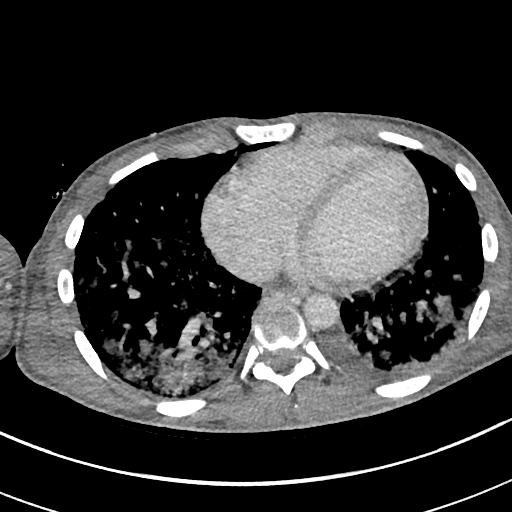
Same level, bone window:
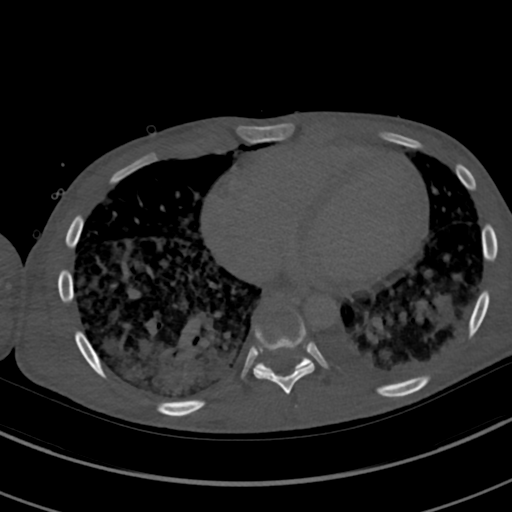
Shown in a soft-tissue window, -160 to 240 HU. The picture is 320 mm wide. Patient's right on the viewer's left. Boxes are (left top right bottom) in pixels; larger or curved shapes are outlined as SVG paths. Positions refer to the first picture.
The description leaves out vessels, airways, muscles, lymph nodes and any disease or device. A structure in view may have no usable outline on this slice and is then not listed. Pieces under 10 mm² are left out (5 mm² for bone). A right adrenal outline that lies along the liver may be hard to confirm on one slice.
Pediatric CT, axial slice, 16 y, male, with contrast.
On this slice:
- Right lung: outline M231 150L236 159L203 199L199 231L218 266L261 290L251 312L245 339L235 340L229 331L221 332L214 326V320L222 314L220 311L197 309L187 317L175 343L168 345L157 338L158 319L154 316L144 323L148 336L138 341L139 348L133 356L124 348L126 334L131 327L129 323L122 324L124 332L118 339L106 337L103 340L102 347L116 361L112 368L109 367L86 336L74 292L75 251L86 218L121 180L144 166L170 158H197Z with a hole M127 239L133 246L130 260L136 259L144 265L139 268L131 265V275L127 282H123L119 259Z with a hole M130 285L141 292L139 298H128L126 289Z; (239 145 255 151)
- Heart: outline M306 142L361 143L394 150L409 161L424 187L427 231L419 249L367 287L322 290L288 283L248 281L220 264L204 239V202L236 162L258 150Z
- Esophagus: outline M280 285L292 286L301 290L303 293L302 299L299 301H292L284 299H272L266 297V288Z
- Spinal canal: outline M282 348L290 350L293 354V363L288 369L285 370L277 369L272 363V355L277 350Z
- Left lung: outline M409 150H419L443 162L469 192L481 229L483 273L474 299L459 317L455 315L447 295L438 294L430 303L422 299L415 304L419 320L427 316L441 326L450 324L453 328L451 337L428 359L378 364L370 353L359 350L346 331L340 306L346 300L352 301L364 294L374 295L391 285L412 268L422 252L428 236V196L420 174L405 153Z with a hole M374 316L382 320L385 330L376 343L371 342L364 331L365 321Z
- Bones: outline M63 269L67 270L70 273L73 283V297L69 302L62 301L57 287V279L59 273Z; outline M77 215L81 216L83 220V225L77 242L71 248L66 244L65 236L72 220Z; outline M77 331H80L85 336L96 353L103 372L106 376L104 378L94 371L81 354L74 338V335Z; outline M151 153L155 154V160L138 167L113 183L110 182L111 177L118 170L128 166L136 160Z; outline M190 399L202 400L205 403L203 406L194 412L183 416H169L157 410L158 404L161 402L181 401Z; outline M283 123L292 124L293 130L289 135L281 140H270L251 143L243 138L236 130L239 126H271Z; outline M298 317L301 318L306 332L301 342L293 348L279 347L274 350H271L266 347H263L261 352L259 350L258 351V354L253 360V363L242 377V371L244 369L246 357L248 355L250 348L252 346L257 348L262 345L255 335L254 327L257 326L260 329L264 339L268 343H273L280 336H286L291 340H294L299 334L298 332L300 323Z; outline M302 357L309 358L314 365V369L312 372L302 376L297 380L288 394L276 383L267 379H259L253 373V368L255 365L257 363L262 362L269 367L275 374L286 376L294 370V367L301 361Z; outline M310 341L315 344L327 363L328 366L326 368L323 367L314 357L306 351L304 346Z; outline M424 375L429 376L427 383L422 388L411 394L395 398L380 395L376 391V389L381 386Z; outline M381 132H392L395 134L411 138L418 141L422 146L413 148L392 141H388L379 135Z; outline M457 164H461L471 172L476 184L475 189H469L460 180L456 173Z; outline M484 290H486L489 294V303L487 311L475 333L471 337H469L468 326L470 316L478 297Z; outline M486 224H489L493 228L497 238V254L493 261L487 260L483 254L482 230Z
- Skin surface: outline M300 112H356L411 120L448 135L479 162L511 212L510 357L393 411L333 425L271 433H194L124 421L89 409L35 383L14 360L1 357L0 240L3 238L21 253L27 252L40 235L62 193L91 164L128 142L189 122L219 117L272 118Z